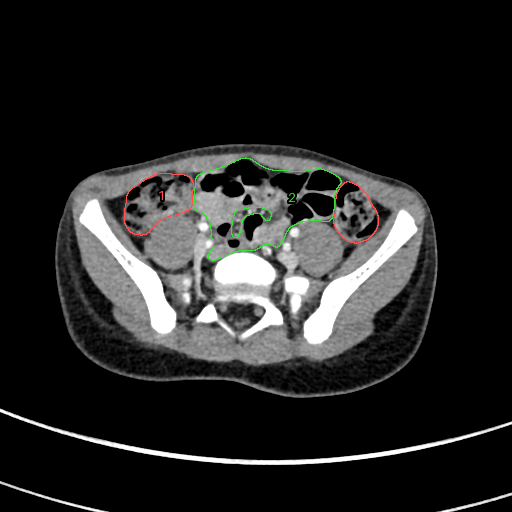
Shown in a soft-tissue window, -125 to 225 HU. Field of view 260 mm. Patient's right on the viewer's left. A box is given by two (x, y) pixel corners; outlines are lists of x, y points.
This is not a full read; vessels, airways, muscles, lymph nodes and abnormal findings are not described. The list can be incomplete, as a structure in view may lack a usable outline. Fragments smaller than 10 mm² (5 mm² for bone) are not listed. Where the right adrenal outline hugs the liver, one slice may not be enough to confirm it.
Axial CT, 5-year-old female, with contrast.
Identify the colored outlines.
1: large intestine
2: small intestine
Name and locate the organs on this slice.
- Large intestine: outline (157, 173) (189, 176) (193, 182) (192, 205) (182, 213) (160, 220) (146, 234) (134, 234) (128, 230) (124, 223) (126, 195) (132, 187); outline (346, 181) (358, 185) (367, 194) (378, 215) (378, 225) (374, 233) (368, 239) (356, 243) (343, 238) (333, 223) (336, 193) (339, 187)
- Small intestine: outline (245, 157) (273, 170) (321, 168) (335, 174) (341, 183) (335, 191) (333, 215) (329, 221) (309, 220) (291, 226) (277, 247) (265, 244) (255, 250) (239, 250) (211, 260) (208, 258) (213, 246) (210, 224) (200, 211) (193, 208) (195, 178) (202, 172) with a hole (249, 207) (267, 209) (271, 213) (270, 218) (266, 220) (260, 213) (246, 215) (238, 235) (234, 237) (231, 233) (234, 213)
- Skeleton: outline (91, 200) (97, 201) (105, 222) (117, 240) (134, 257) (156, 273) (161, 282) (165, 300) (175, 313) (175, 324) (170, 331) (160, 333) (152, 326) (148, 307) (140, 289) (101, 240) (80, 221) (79, 218) (84, 208); (197, 304)-(217, 322); outline (234, 253) (253, 254) (266, 261) (272, 267) (275, 273) (272, 281) (267, 285) (255, 285) (247, 282) (229, 284) (219, 282) (215, 277) (215, 269) (218, 262); outline (239, 294) (252, 294) (254, 296) (266, 298) (280, 312) (282, 322) (280, 324) (270, 324) (243, 337) (242, 335) (263, 317) (266, 312) (266, 309) (263, 305) (253, 301) (250, 298) (238, 299) (235, 297); outline (291, 277) (302, 277) (308, 281) (308, 286) (306, 290) (299, 295) (299, 306) (295, 311) (292, 310) (291, 302) (293, 292) (287, 291) (285, 286) (286, 279); outline (401, 210) (407, 212) (413, 219) (417, 229) (415, 232) (350, 294) (337, 313) (330, 334) (319, 343) (310, 343) (304, 336) (304, 324) (320, 306) (324, 290) (335, 279) (355, 271) (379, 249)
- Outer skin contour: outline (263, 143) (312, 150) (400, 180) (422, 196) (435, 229) (437, 277) (429, 322) (412, 359) (379, 383) (352, 393) (320, 398) (281, 396) (221, 380) (139, 380) (108, 371) (88, 359) (68, 333) (55, 279) (58, 224) (64, 204) (76, 185) (101, 170) (182, 150) (218, 144)